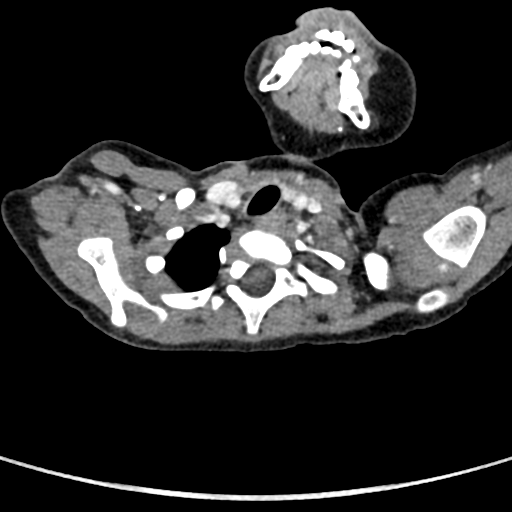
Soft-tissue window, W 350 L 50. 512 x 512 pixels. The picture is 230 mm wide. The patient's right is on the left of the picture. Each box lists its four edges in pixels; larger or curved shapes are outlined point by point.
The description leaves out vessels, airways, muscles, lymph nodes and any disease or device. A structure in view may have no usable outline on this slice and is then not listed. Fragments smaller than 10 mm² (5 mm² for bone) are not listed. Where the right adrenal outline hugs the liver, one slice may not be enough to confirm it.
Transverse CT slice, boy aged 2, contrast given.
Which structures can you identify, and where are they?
The right lung is at outline (206, 224) (225, 230) (229, 238) (217, 252) (218, 267) (211, 282) (200, 289) (189, 290) (181, 286) (167, 271) (166, 258) (177, 242) (187, 233); 5.6 cm². Spinal canal: left=243, top=262, right=274, bottom=297. Esophagus: left=256, top=207, right=287, bottom=229. Bones: outline (91, 238) (106, 238) (110, 241) (120, 278) (127, 287) (143, 299) (143, 303) (130, 300) (126, 300) (122, 303) (125, 320) (121, 324) (115, 323) (112, 319) (110, 301) (100, 285) (93, 266) (79, 253) (78, 249) (80, 245) (85, 240); left=146, top=256, right=163, bottom=271; left=164, top=289, right=220, bottom=308; left=168, top=228, right=181, bottom=238; left=176, top=189, right=193, bottom=207; left=220, top=250, right=225, bottom=259; outline (253, 231) (271, 234) (283, 242) (290, 253) (284, 267) (293, 278) (302, 282) (304, 279) (300, 268) (305, 268) (331, 282) (334, 289) (329, 293) (322, 293) (308, 285) (302, 294) (294, 293) (282, 297) (265, 311) (257, 328) (251, 331) (242, 309) (229, 295) (228, 289) (235, 286) (252, 298) (262, 297) (273, 287) (278, 269) (274, 262) (252, 256) (242, 246) (240, 242) (242, 237); left=231, top=261, right=246, bottom=276; outline (322, 30) (340, 32) (352, 43) (352, 48) (349, 50) (339, 49) (336, 54) (323, 52) (311, 53) (301, 61) (289, 79) (282, 86) (277, 89) (262, 89) (261, 83) (263, 79) (289, 47) (295, 44) (316, 41) (318, 39) (318, 33); outline (299, 242) (305, 246) (311, 246) (317, 248) (321, 252) (327, 252) (338, 257) (342, 261) (342, 265) (340, 267) (336, 267) (319, 254) (310, 254) (300, 249) (298, 247); outline (345, 62) (350, 63) (357, 77) (357, 87) (361, 95) (363, 106) (368, 115) (368, 123) (363, 127) (358, 126) (339, 107) (341, 79) (340, 69); left=365, top=254, right=387, bottom=287; left=420, top=292, right=444, bottom=309; left=425, top=206, right=485, bottom=265. The skin surface is at outline (320, 7) (339, 8) (357, 17) (405, 59) (416, 86) (413, 117) (399, 137) (381, 146) (346, 152) (333, 161) (331, 169) (342, 191) (350, 199) (359, 200) (401, 176) (442, 170) (471, 154) (510, 140) (510, 272) (440, 323) (366, 343) (310, 345) (263, 352) (160, 351) (126, 344) (97, 329) (46, 284) (1, 226) (1, 196) (55, 172) (83, 150) (104, 141) (127, 142) (195, 167) (261, 153) (268, 145) (268, 133) (246, 86) (246, 62) (262, 41).